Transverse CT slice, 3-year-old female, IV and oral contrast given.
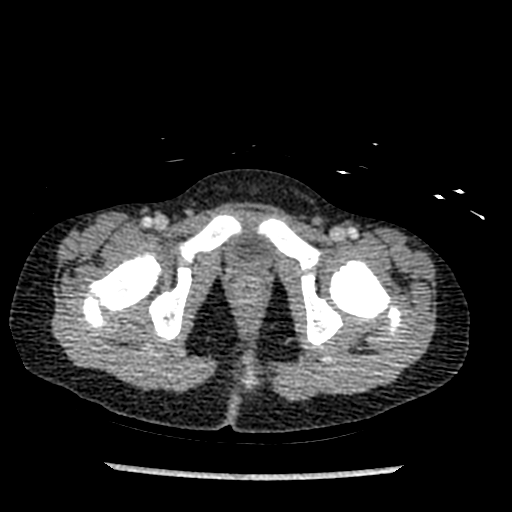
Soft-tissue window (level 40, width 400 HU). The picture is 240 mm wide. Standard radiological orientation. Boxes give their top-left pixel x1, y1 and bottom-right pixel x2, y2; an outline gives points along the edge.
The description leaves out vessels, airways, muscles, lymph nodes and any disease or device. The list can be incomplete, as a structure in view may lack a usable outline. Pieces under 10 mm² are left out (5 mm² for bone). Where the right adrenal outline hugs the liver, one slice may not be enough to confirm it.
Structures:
Right proximal femur: outline [146, 254, 157, 262, 160, 270, 159, 276, 150, 291, 135, 303, 114, 312, 106, 311, 100, 328, 90, 324, 83, 312, 84, 298, 89, 286, 120, 264]
Urinary bladder: outline [240, 232, 257, 232, 266, 236, 273, 244, 274, 254, 272, 258, 268, 261, 253, 265, 239, 264, 230, 261, 225, 255, 225, 246, 234, 235]
Rectum: outline [242, 273, 259, 273, 266, 279, 268, 285, 265, 300, 257, 320, 248, 327, 240, 323, 232, 305, 229, 289, 230, 278]
Left proximal femur: outline [352, 260, 360, 262, 398, 305, 402, 320, 396, 329, 392, 330, 390, 328, 387, 319, 382, 314, 374, 317, 359, 316, 342, 309, 334, 301, 330, 287, 332, 277, 340, 267]
Other bones: outline [179, 267, 185, 267, 190, 270, 191, 282, 185, 299, 180, 330, 175, 337, 169, 340, 157, 334, 158, 333, 154, 327, 151, 314, 149, 312, 149, 307, 158, 296, 166, 291, 170, 292, 177, 285]; outline [221, 215, 228, 215, 233, 217, 238, 222, 240, 230, 229, 235, 218, 246, 209, 251, 199, 250, 195, 252, 191, 261, 185, 259, 181, 253, 181, 247, 186, 242, 195, 237, 215, 217]; outline [270, 218, 282, 221, 301, 240, 319, 253, 317, 256, 317, 261, 310, 268, 303, 270, 300, 262, 296, 258, 286, 255, 280, 251, 265, 233, 261, 233, 259, 231, 259, 227, 262, 222]; outline [309, 273, 313, 274, 314, 277, 313, 282, 316, 295, 325, 300, 328, 306, 337, 313, 342, 322, 332, 336, 317, 345, 309, 341, 307, 337, 306, 308, 301, 288, 301, 277]
Skin surface: outline [237, 168, 285, 174, 340, 208, 400, 226, 428, 244, 452, 271, 467, 304, 468, 347, 456, 373, 434, 391, 362, 421, 300, 432, 246, 434, 225, 430, 182, 430, 123, 417, 42, 379, 27, 366, 13, 334, 10, 310, 22, 267, 44, 233, 70, 217, 120, 204, 163, 200, 206, 176]